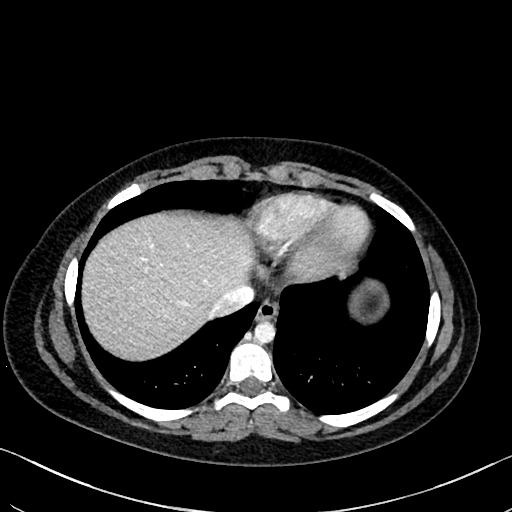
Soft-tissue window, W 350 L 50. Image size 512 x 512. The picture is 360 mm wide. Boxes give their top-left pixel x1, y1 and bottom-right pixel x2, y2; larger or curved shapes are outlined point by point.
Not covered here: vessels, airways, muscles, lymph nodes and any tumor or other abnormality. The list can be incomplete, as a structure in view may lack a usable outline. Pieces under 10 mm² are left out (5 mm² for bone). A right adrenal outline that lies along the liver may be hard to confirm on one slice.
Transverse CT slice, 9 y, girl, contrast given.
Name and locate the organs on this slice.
- Spinal canal: x1=241 y1=377 x2=261 y2=395
- Right lung: outline [252, 303, 257, 304, 255, 314, 231, 348, 217, 384, 201, 400, 176, 409, 137, 401, 115, 387, 94, 362, 84, 342, 77, 314, 79, 307, 87, 331, 104, 352, 118, 360, 139, 364, 169, 354, 209, 322, 225, 318]; outline [189, 180, 197, 182, 218, 180, 230, 184, 240, 192, 239, 198, 231, 209, 170, 205, 156, 211, 136, 215, 106, 231, 88, 250, 89, 242, 98, 225, 113, 208, 157, 186]; 54.0 cm²
- Left lung: outline [378, 208, 402, 224, 417, 247, 429, 291, 423, 340, 407, 370, 384, 395, 351, 411, 320, 413, 299, 401, 276, 370, 274, 341, 278, 331, 280, 299, 288, 290, 302, 290, 308, 294, 338, 285, 347, 321, 360, 330, 377, 328, 394, 307, 388, 282, 361, 269, 378, 233]; 84.6 cm²
- Heart: outline [293, 191, 311, 192, 335, 203, 361, 205, 369, 217, 372, 232, 367, 250, 354, 273, 342, 279, 335, 273, 316, 281, 289, 283, 275, 293, 256, 274, 258, 253, 246, 218, 250, 210, 263, 200]; 46.8 cm²
- Esophagus: x1=256 y1=300 x2=277 y2=322; 1.9 cm²
- Liver: outline [174, 212, 241, 220, 255, 247, 253, 272, 248, 283, 221, 295, 209, 309, 206, 319, 174, 347, 155, 357, 126, 359, 105, 348, 88, 325, 82, 301, 85, 267, 97, 244, 115, 229, 145, 216]; 92.0 cm²
- Bones: x1=64 y1=259 x2=77 y2=303; outline [133, 184, 136, 184, 140, 189, 140, 192, 138, 194, 125, 199, 112, 207, 108, 207, 110, 201, 116, 195]; outline [111, 391, 150, 408, 160, 410, 188, 410, 189, 413, 182, 417, 172, 420, 155, 420, 146, 417, 127, 407, 121, 403, 111, 393]; outline [268, 391, 275, 396, 281, 396, 286, 398, 288, 400, 287, 409, 282, 411, 273, 403, 270, 402, 261, 403, 251, 409, 234, 401, 227, 403, 218, 409, 216, 408, 216, 403, 230, 392, 241, 396, 254, 398]; x1=230 y1=344 x2=271 y2=381; outline [392, 395, 395, 395, 395, 398, 383, 409, 356, 423, 346, 426, 335, 426, 326, 423, 320, 419, 323, 416, 341, 415, 355, 412]; outline [372, 194, 384, 198, 403, 210, 411, 220, 413, 229, 410, 229, 391, 213, 379, 205, 371, 198]; x1=426 y1=293 x2=440 y2=344
- Skin surface: outline [226, 136, 312, 140, 357, 151, 404, 181, 443, 223, 467, 266, 475, 289, 479, 344, 462, 387, 450, 403, 426, 424, 381, 447, 330, 461, 276, 467, 220, 465, 161, 455, 90, 431, 52, 413, 21, 385, 1, 344, 1, 308, 20, 266, 53, 219, 85, 190, 141, 156, 181, 142]